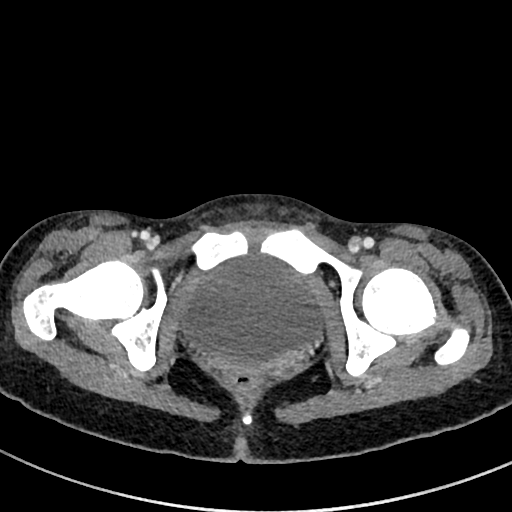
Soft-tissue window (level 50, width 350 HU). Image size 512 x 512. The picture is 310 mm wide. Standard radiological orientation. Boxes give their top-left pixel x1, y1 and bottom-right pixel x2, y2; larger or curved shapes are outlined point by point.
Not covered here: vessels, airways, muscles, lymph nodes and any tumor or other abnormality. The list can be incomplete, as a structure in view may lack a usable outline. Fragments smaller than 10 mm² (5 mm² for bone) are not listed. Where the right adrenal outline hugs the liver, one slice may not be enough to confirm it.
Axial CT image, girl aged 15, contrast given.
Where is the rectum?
At x1=227 y1=371 x2=261 y2=396; 2.5 cm².
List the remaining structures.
- Urinary bladder: outline [245, 254, 277, 258, 302, 278, 322, 318, 322, 332, 315, 341, 256, 364, 217, 358, 200, 351, 190, 342, 185, 330, 186, 314, 199, 283, 222, 262]; 42.4 cm²
- Uterus and cervix: x1=260 y1=356 x2=294 y2=376; 1.8 cm²
- Right proximal femur: outline [108, 261, 129, 266, 139, 277, 142, 300, 130, 316, 90, 318, 58, 306, 53, 310, 56, 334, 52, 339, 39, 337, 31, 330, 23, 312, 24, 299, 30, 292, 40, 286, 66, 284]; 19.2 cm²
- Left femoral head: outline [391, 268, 412, 272, 426, 286, 434, 305, 434, 319, 427, 327, 414, 333, 392, 334, 378, 330, 368, 321, 363, 310, 364, 289, 376, 274]; x1=434 y1=328 x2=468 y2=364; 17.0 cm²
- Other bones: outline [153, 270, 158, 272, 161, 279, 166, 303, 156, 332, 154, 346, 155, 362, 149, 369, 142, 371, 131, 363, 127, 350, 112, 333, 112, 329, 126, 318, 132, 315, 135, 316, 142, 309, 149, 309, 154, 305, 158, 285]; x1=192 y1=232 x2=247 y2=269; x1=242 y1=415 x2=251 y2=423; outline [291, 230, 301, 232, 328, 254, 351, 269, 361, 272, 352, 295, 353, 310, 360, 321, 388, 334, 395, 341, 392, 348, 375, 357, 357, 376, 346, 369, 349, 347, 340, 307, 342, 286, 337, 270, 330, 263, 320, 261, 313, 271, 303, 273, 285, 260, 261, 250, 268, 236]
- Skin surface: outline [235, 194, 288, 196, 350, 221, 420, 224, 447, 232, 474, 248, 510, 291, 510, 407, 465, 427, 372, 453, 304, 463, 254, 465, 199, 461, 121, 445, 72, 429, 1, 395, 0, 260, 21, 235, 40, 221, 64, 212, 106, 209, 164, 218]